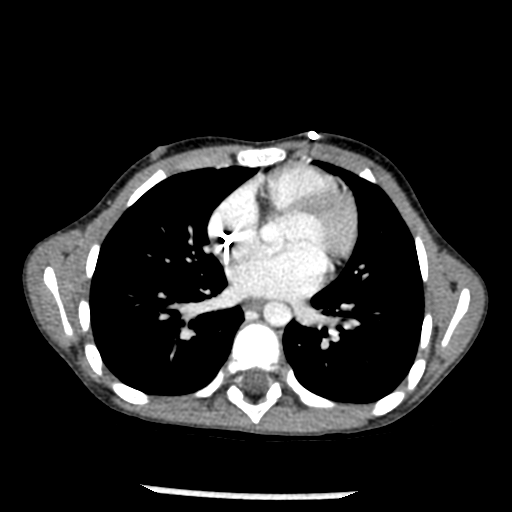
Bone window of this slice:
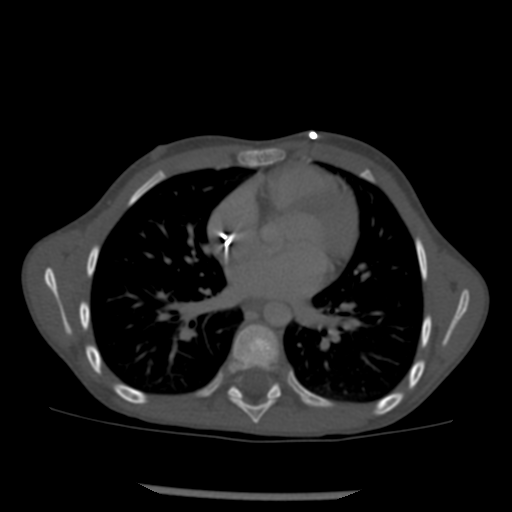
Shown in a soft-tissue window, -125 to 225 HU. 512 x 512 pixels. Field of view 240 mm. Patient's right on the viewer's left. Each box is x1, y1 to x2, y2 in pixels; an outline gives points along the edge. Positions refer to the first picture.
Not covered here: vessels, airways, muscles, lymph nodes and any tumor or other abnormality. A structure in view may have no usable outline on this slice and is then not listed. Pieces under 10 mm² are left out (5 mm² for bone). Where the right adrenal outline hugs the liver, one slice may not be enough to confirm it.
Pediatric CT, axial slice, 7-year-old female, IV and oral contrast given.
Structures:
The vertebral canal is at outline [252, 368, 260, 368, 269, 377, 270, 386, 268, 390, 259, 395, 250, 394, 246, 392, 241, 386, 241, 380, 243, 375]. The right lung is at outline [232, 166, 249, 168, 253, 173, 213, 209, 206, 226, 207, 242, 202, 246, 206, 254, 219, 262, 226, 284, 215, 295, 209, 289, 202, 289, 206, 297, 200, 301, 174, 301, 165, 307, 178, 313, 177, 337, 185, 341, 195, 335, 189, 323, 200, 314, 238, 307, 243, 319, 233, 335, 227, 357, 212, 379, 194, 391, 158, 394, 132, 387, 106, 365, 92, 329, 90, 290, 102, 244, 125, 211, 160, 182, 184, 172]. Left lung at outline [327, 166, 349, 171, 385, 193, 411, 235, 421, 276, 423, 317, 413, 361, 391, 391, 368, 402, 335, 400, 311, 391, 298, 380, 284, 352, 284, 330, 292, 321, 323, 330, 325, 335, 319, 344, 323, 350, 340, 339, 340, 328, 352, 330, 359, 324, 346, 314, 353, 307, 351, 303, 343, 302, 334, 314, 326, 314, 311, 302, 340, 274, 352, 255, 359, 234, 354, 194, 345, 181, 330, 172]. The heart is at outline [288, 160, 319, 168, 345, 185, 355, 211, 355, 240, 337, 270, 317, 290, 292, 299, 249, 295, 234, 285, 214, 254, 207, 233, 208, 222, 221, 203, 246, 180, 265, 168]. Esophagus at x1=245 y1=299 x2=263 y2=310. Bone: outline [48, 267, 50, 267, 53, 270, 56, 279, 59, 298, 65, 316, 72, 331, 70, 335, 67, 334, 64, 329, 58, 303, 51, 290, 44, 282, 44, 272]; x1=79 y1=301 x2=89 y2=330; x1=85 y1=345 x2=101 y2=374; x1=86 y1=245 x2=98 y2=277; x1=113 y1=383 x2=147 y2=404; outline [159, 170, 161, 170, 165, 176, 147, 189, 135, 201, 128, 205, 127, 203, 131, 195]; x1=197 y1=372 x2=223 y2=396; outline [274, 383, 277, 383, 279, 385, 281, 394, 263, 413, 256, 423, 252, 421, 251, 418, 229, 398, 227, 393, 232, 386, 235, 386, 241, 392, 242, 399, 246, 403, 256, 406, 263, 403, 267, 399, 266, 395, 268, 390]; outline [258, 322, 269, 326, 275, 332, 278, 344, 277, 360, 269, 365, 272, 367, 270, 369, 265, 369, 255, 365, 245, 369, 237, 369, 232, 372, 229, 369, 229, 365, 235, 360, 232, 354, 238, 334, 245, 327]; outline [267, 148, 277, 148, 283, 151, 283, 158, 265, 165, 254, 166, 243, 164, 238, 159, 238, 155, 242, 151, 262, 150]; outline [290, 370, 296, 381, 303, 388, 312, 394, 329, 401, 332, 405, 328, 407, 320, 407, 305, 403, 287, 382, 287, 375]; x1=360 y1=169 x2=374 y2=181; x1=373 y1=392 x2=403 y2=414; x1=408 y1=359 x2=425 y2=389; x1=416 y1=237 x2=427 y2=280; x1=421 y1=315 x2=432 y2=347; outline [464, 289, 467, 289, 469, 292, 469, 301, 467, 309, 456, 324, 449, 337, 448, 342, 444, 346, 442, 345, 442, 341, 455, 313, 460, 298, 460, 294]. Body surface (skin): outline [303, 132, 324, 132, 357, 140, 386, 157, 403, 175, 431, 223, 473, 267, 485, 286, 485, 317, 469, 349, 443, 380, 408, 413, 387, 425, 355, 433, 282, 437, 197, 429, 137, 419, 107, 406, 82, 383, 48, 343, 32, 317, 23, 288, 24, 264, 32, 249, 84, 214, 128, 168, 161, 146, 204, 136, 267, 140].